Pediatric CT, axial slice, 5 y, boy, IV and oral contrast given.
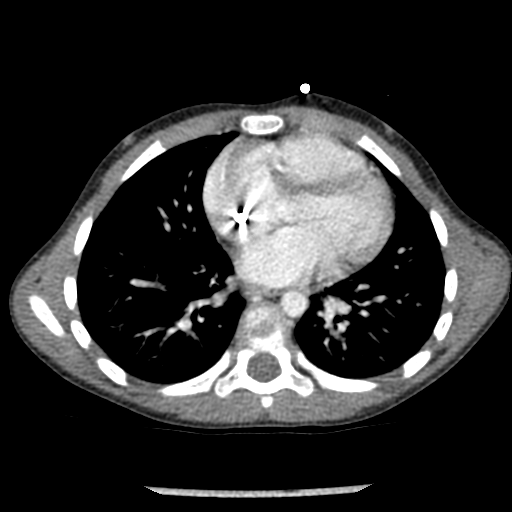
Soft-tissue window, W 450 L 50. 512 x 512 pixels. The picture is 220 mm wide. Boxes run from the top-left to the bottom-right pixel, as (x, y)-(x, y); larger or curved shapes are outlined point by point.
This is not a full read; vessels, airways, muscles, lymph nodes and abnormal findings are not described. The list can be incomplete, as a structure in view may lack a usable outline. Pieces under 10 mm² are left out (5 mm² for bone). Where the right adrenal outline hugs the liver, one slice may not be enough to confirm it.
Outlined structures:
| Structure | Location |
|---|---|
| Spinal canal | (250, 356)-(278, 380) |
| Right lung | outline (228, 131) (236, 135) (207, 172) (203, 202) (210, 223) (232, 260) (234, 283) (246, 299) (235, 336) (221, 357) (199, 375) (169, 384) (136, 379) (102, 352) (81, 320) (76, 281) (80, 256) (94, 220) (124, 181) (180, 142) |
| Left lung | outline (394, 181) (403, 185) (420, 204) (435, 232) (444, 266) (439, 313) (427, 339) (397, 366) (365, 376) (337, 374) (308, 358) (296, 339) (295, 328) (300, 319) (313, 310) (329, 333) (339, 338) (347, 330) (352, 315) (364, 316) (367, 313) (364, 302) (347, 301) (335, 295) (332, 289) (371, 262) (386, 244) (395, 221) |
| Heart | outline (295, 131) (338, 138) (363, 154) (376, 167) (389, 190) (391, 223) (378, 251) (346, 275) (296, 286) (256, 283) (238, 276) (233, 258) (210, 223) (203, 202) (206, 178) (215, 159) (236, 138) (248, 136) (275, 144) |
| Esophagus | (258, 287)-(281, 298) |
| Bones | outline (31, 296) (37, 296) (45, 302) (63, 331) (61, 335) (56, 335) (52, 332) (35, 314) (30, 303); (63, 277)-(76, 309); (71, 320)-(90, 347); (73, 217)-(91, 254); (97, 358)-(125, 385); outline (156, 141) (159, 141) (164, 150) (152, 157) (131, 175) (123, 180) (122, 176) (130, 165); outline (226, 352) (229, 353) (229, 362) (227, 366) (215, 378) (206, 391) (185, 395) (166, 395) (161, 391) (168, 386) (185, 382) (203, 374) (213, 367); outline (277, 324) (282, 329) (283, 346) (290, 354) (290, 364) (299, 374) (310, 380) (312, 391) (303, 396) (286, 387) (272, 393) (259, 394) (244, 387) (237, 387) (225, 396) (218, 395) (215, 390) (216, 384) (233, 369) (237, 363) (238, 352) (251, 349) (251, 338) (268, 336) (275, 330) with a hole (258, 350) (269, 351) (278, 359) (281, 367) (281, 373) (269, 382) (258, 382) (246, 373) (248, 359); (242, 115)-(282, 133); (247, 308)-(268, 326); (261, 396)-(272, 407); outline (299, 352) (309, 363) (328, 374) (345, 379) (368, 381) (375, 384) (375, 386) (369, 390) (360, 392) (344, 392) (324, 387) (321, 385) (314, 374) (309, 369) (298, 362) (297, 354); outline (365, 135) (393, 161) (399, 170) (399, 175) (391, 171) (371, 152) (357, 142); (404, 350)-(430, 377); (430, 210)-(447, 245); (434, 312)-(451, 340); (445, 269)-(457, 301) |
| Skin surface | outline (300, 92) (315, 92) (348, 102) (385, 122) (422, 155) (466, 213) (510, 246) (510, 300) (458, 362) (405, 401) (362, 421) (327, 427) (201, 429) (149, 419) (90, 393) (56, 373) (26, 345) (11, 317) (9, 302) (13, 283) (27, 261) (64, 220) (98, 165) (122, 139) (147, 122) (181, 108) (206, 103) (262, 103) |